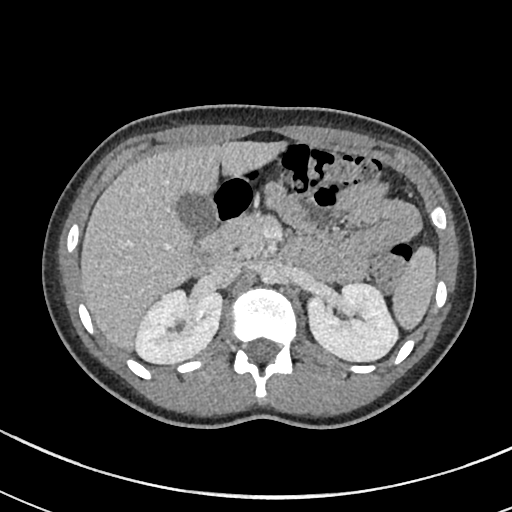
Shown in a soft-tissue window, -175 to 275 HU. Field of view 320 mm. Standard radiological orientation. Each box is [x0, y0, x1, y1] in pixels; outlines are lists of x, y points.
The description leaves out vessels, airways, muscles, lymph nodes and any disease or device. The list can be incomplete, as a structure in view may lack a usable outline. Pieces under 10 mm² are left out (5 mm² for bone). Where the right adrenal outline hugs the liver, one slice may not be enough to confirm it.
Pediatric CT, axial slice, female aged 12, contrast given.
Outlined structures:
Vertebral canal: outline 259,338 269,339 274,342 277,346 277,353 274,358 270,361 264,363 257,363 252,361 248,356 248,344 251,341
Liver: outline 240,141 284,141 287,144 263,165 246,171 225,175 220,163 216,182 208,192 189,189 174,197 173,214 192,240 190,275 160,293 146,306 135,327 132,351 121,349 110,342 97,326 81,285 82,243 99,196 121,171 147,156 177,148
Gallbladder: outline 195,191 203,192 208,197 215,209 218,220 217,225 213,230 200,237 191,233 182,224 175,211 176,199 181,194
Spleen: outline 423,246 430,246 435,255 435,282 431,298 423,316 412,329 407,330 396,320 393,311 393,300 413,256
Pancreas: outline 260,214 271,214 275,216 280,221 283,229 268,228 261,232 261,240 264,248 260,255 241,260 230,259 226,255 226,246 230,238 245,221
Duodenum: outline 238,220 240,220 241,223 229,236 224,247 224,255 229,260 229,262 223,265 214,266 199,277 195,278 192,275 193,248 195,243 198,240 207,237 224,224
Small bowel: outline 269,180 278,182 296,197 303,197 326,183 351,187 386,182 392,198 399,197 419,210 423,226 409,241 396,241 380,252 371,265 368,280 327,283 280,261 278,248 292,227 263,202 263,188
Large bowel: outline 258,168 261,168 262,171 258,177 251,181 254,193 253,200 249,208 241,216 221,222 217,209 211,199 211,194 214,188 230,176 236,176; outline 293,142 306,142 337,152 375,157 383,162 384,168 377,179 366,184 342,186 334,181 327,181 305,195 298,196 285,182 279,163 280,155; outline 400,242 409,244 413,248 413,253 393,293 391,295 386,295 374,281 374,264 384,251 394,244
Right kidney: outline 177,289 182,289 189,300 214,292 221,295 222,307 217,332 203,349 186,360 170,364 145,361 138,355 134,345 140,321 146,310 160,296
Left kidney: outline 358,282 372,285 381,293 399,332 394,345 385,355 368,362 350,361 332,353 316,341 309,327 308,300 312,296 318,296 339,318 361,320 363,318 350,308 341,296 344,285
Bone: [67, 225, 78, 251]; [78, 304, 93, 332]; outline 128,360 133,360 143,366 150,373 150,377 146,379 134,373 128,366; [178, 361, 200, 372]; outline 259,288 270,289 281,294 291,305 295,318 295,335 289,342 291,372 285,374 276,372 268,377 265,381 266,394 263,397 256,395 256,383 248,371 241,374 234,369 236,354 241,350 247,356 247,361 257,368 258,375 263,377 267,366 275,362 276,356 284,346 263,336 245,342 234,333 234,303 242,294; [351, 366, 374, 373]; [395, 340, 413, 363]; [431, 207, 445, 228]; [435, 281, 446, 307]
Body surface (skin): outline 210,104 314,106 353,112 385,122 423,145 455,188 469,221 475,253 475,291 469,315 453,344 431,371 405,396 376,415 330,429 297,427 269,419 212,429 173,425 141,413 105,390 78,364 61,340 44,297 42,254 48,223 63,190 85,160 124,125 160,112